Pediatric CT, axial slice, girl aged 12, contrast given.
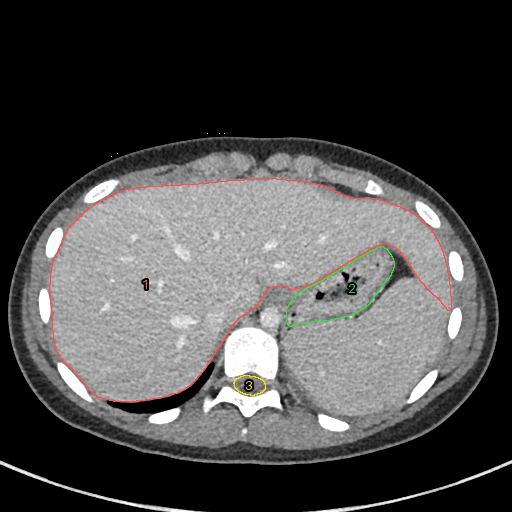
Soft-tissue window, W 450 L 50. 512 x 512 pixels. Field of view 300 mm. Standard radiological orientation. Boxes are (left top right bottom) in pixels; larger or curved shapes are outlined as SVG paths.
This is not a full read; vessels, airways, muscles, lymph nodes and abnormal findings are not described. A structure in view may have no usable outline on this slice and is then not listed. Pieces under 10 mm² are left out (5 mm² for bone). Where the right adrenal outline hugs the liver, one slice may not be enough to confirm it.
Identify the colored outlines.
1: liver
2: stomach
3: vertebral canal
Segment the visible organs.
| Organ or tissue | Where |
|---|---|
| Vertebral canal | (233 375 265 395) |
| Right lung | outline M210 366L211 370L207 378L197 391L185 401L174 407L154 412H135L129 411L121 407L122 404L148 402L168 398L176 394H179L191 387Z; area 3.3 cm² |
| Esophagus | (267 288 289 307); area 1.3 cm² |
| Liver | outline M254 178L311 182L345 196L376 198L409 210L432 230L441 246L450 284L451 309L447 310L424 286L397 249L383 243L304 287H270L258 304L231 326L209 363L185 389L136 401H113L94 395L60 358L53 340L50 272L68 227L89 207L121 190Z; area 178.0 cm² |
| Spleen | outline M405 277L416 280L446 313L445 342L437 361L400 402L384 411L342 415L314 403L288 375L282 358L284 334L299 324L357 317L397 280Z; area 50.8 cm² |
| Stomach | outline M380 246L391 254L394 267L389 278L368 305L344 317L301 322L292 326L287 324L286 308L297 293Z; area 15.6 cm² |
| Bone | (38 289 50 322); (45 228 62 257); outline M59 362L65 365L84 386L88 395L91 398V401H88L78 395L65 382L58 370L57 365Z; outline M109 180H115L117 181V183L107 195L94 202H86L84 200L86 194L91 189Z; (149 408 179 424); outline M225 386L245 396H257L270 390H275L279 396L280 408L275 406H264L256 410L250 416H245L238 406L234 403L220 401L211 406L207 411H205V400L207 399L212 401L215 399L222 388Z; (224 327 277 379); (318 414 348 431); (365 180 381 193); outline M433 370L437 371L433 383L421 396L412 402H408L407 401L413 389L428 373Z; outline M418 201L430 208L438 217L440 222L438 227L431 226L418 213L416 209V202Z; (447 308 461 338); (448 251 463 280) |
| Body surface (skin) | outline M212 136L303 137L350 146L415 175L455 210L479 246L491 274L497 298L498 330L493 354L482 378L445 420L406 443L346 461L297 465L199 463L145 453L100 439L61 420L37 397L23 376L12 349L8 298L18 257L39 217L71 184L114 158L144 148Z |